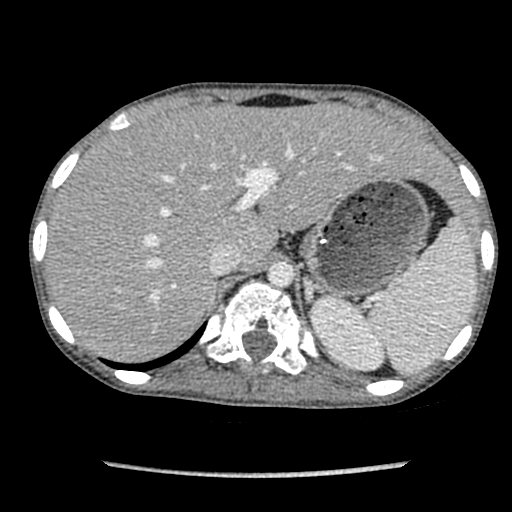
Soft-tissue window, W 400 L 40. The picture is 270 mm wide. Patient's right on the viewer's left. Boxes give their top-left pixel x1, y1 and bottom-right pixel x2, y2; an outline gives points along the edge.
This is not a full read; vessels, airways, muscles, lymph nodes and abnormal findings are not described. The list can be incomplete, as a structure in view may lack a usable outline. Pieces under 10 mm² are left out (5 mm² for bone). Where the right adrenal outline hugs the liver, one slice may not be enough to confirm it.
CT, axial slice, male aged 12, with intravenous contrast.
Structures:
[{"structure": "liver", "location": ["outline [318, 102, 341, 102, 372, 110, 438, 148, 453, 165, 476, 208, 478, 251, 464, 221, 426, 184, 406, 176, 370, 176, 345, 189, 307, 227, 281, 229, 275, 246, 254, 269, 219, 275, 213, 282, 200, 319, 191, 332, 169, 351, 145, 361, 120, 362, 99, 355, 81, 342, 66, 323, 50, 291, 45, 262, 52, 206, 61, 187, 88, 149, 102, 138, 125, 128, 190, 110, 218, 105, 288, 107]"]},
{"structure": "right lung", "location": ["outline [198, 331, 200, 332, 200, 334, 196, 341, 184, 353, 162, 365, 141, 370, 119, 368, 114, 365, 135, 365, 153, 362, 177, 350]"]},
{"structure": "right adrenal gland", "location": ["x1=207 y1=284 x2=216 y2=311"]},
{"structure": "spinal canal", "location": ["outline [253, 332, 264, 332, 269, 335, 272, 339, 273, 347, 270, 353, 267, 356, 260, 359, 252, 357, 248, 354, 245, 349, 246, 338]"]},
{"structure": "stomach", "location": ["outline [373, 177, 395, 178, 421, 193, 428, 208, 425, 235, 409, 263, 389, 282, 361, 294, 334, 293, 310, 275, 299, 255, 300, 243, 343, 194, 359, 182]"]},
{"structure": "left adrenal gland", "location": ["outline [304, 274, 307, 274, 312, 281, 324, 289, 322, 293, 314, 292, 313, 301, 309, 304, 306, 303, 304, 298, 302, 283, 302, 277]"]},
{"structure": "left kidney", "location": ["outline [326, 295, 348, 300, 365, 317, 384, 349, 384, 362, 379, 367, 368, 371, 352, 369, 337, 361, 324, 348, 312, 327, 309, 313, 313, 304]"]},
{"structure": "spleen", "location": ["outline [454, 216, 465, 227, 476, 264, 476, 293, 472, 309, 455, 337, 427, 367, 408, 375, 399, 373, 391, 367, 386, 348, 367, 313]"]},
{"structure": "bones", "location": ["outline [42, 221, 45, 222, 47, 229, 46, 247, 41, 259, 38, 260, 33, 250, 33, 236, 36, 227]", "outline [51, 307, 54, 307, 62, 317, 71, 332, 74, 340, 72, 342, 66, 340, 53, 326, 49, 316, 49, 310]", "outline [72, 154, 77, 154, 77, 160, 75, 165, 66, 178, 58, 186, 53, 187, 52, 181, 55, 173, 62, 163]", "x1=110 y1=114 x2=128 y2=129", "outline [117, 370, 142, 372, 149, 377, 143, 383, 132, 384, 125, 382, 117, 377, 115, 374]", "outline [254, 283, 264, 284, 277, 291, 281, 289, 287, 294, 299, 322, 297, 349, 305, 361, 297, 373, 286, 371, 273, 361, 263, 361, 277, 345, 277, 338, 267, 330, 248, 330, 241, 335, 249, 361, 238, 357, 222, 362, 210, 356, 208, 346, 220, 338, 220, 333, 206, 341, 200, 341, 213, 316, 219, 317, 219, 330, 222, 330, 226, 320, 225, 309, 242, 288]", "x1=300 y1=331 x2=316 y2=356", "outline [384, 380, 399, 380, 402, 382, 402, 385, 396, 391, 384, 395, 374, 394, 367, 389, 367, 386, 369, 384]", "outline [468, 325, 471, 327, 471, 333, 465, 345, 454, 356, 449, 359, 445, 359, 444, 356, 451, 343, 461, 330]", "x1=460 y1=165 x2=479 y2=196", "outline [484, 231, 486, 231, 490, 235, 494, 248, 493, 260, 491, 266, 488, 269, 485, 268, 481, 255, 481, 237]"]},
{"structure": "skin surface", "location": ["outline [193, 82, 352, 84, 373, 88, 413, 107, 461, 152, 477, 172, 487, 195, 497, 236, 497, 267, 483, 324, 470, 351, 458, 365, 425, 391, 389, 406, 363, 409, 241, 407, 127, 393, 87, 373, 57, 347, 40, 314, 28, 248, 32, 217, 50, 172, 77, 141, 122, 106, 159, 90]"]}]